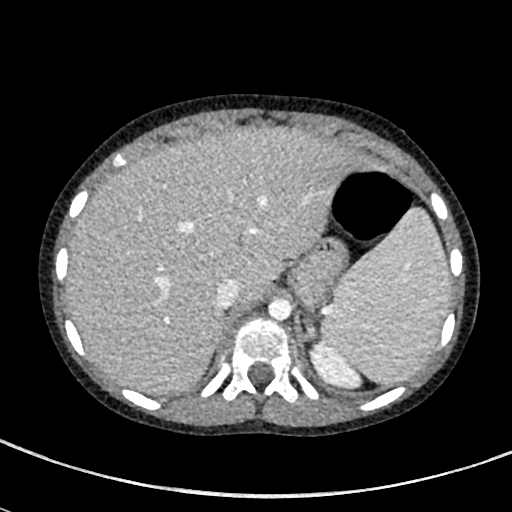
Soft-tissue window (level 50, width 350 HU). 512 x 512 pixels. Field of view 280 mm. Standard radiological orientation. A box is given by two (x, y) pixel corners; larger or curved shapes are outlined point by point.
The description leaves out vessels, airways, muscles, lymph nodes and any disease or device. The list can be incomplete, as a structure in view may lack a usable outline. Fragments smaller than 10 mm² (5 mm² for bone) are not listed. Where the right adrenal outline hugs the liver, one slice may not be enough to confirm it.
Transverse CT slice, male, 6 years old, with contrast.
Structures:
- Liver: outline (264, 125) (308, 130) (375, 156) (388, 166) (349, 167) (337, 178) (323, 211) (317, 241) (275, 280) (281, 291) (275, 299) (250, 299) (225, 311) (224, 323) (207, 367) (190, 389) (181, 393) (153, 394) (121, 383) (89, 354) (68, 298) (67, 273) (72, 234) (82, 213) (105, 182) (144, 158) (205, 134)
- Vertebral canal: (247, 362)-(274, 388)
- Stomach: outline (327, 237) (336, 237) (344, 242) (349, 251) (349, 263) (327, 301) (318, 309) (309, 311) (303, 308) (292, 295) (288, 284) (288, 271) (319, 241)
- Left adrenal: (303, 319)-(316, 341)
- Left kidney: (311, 341)-(361, 388)
- Spleen: outline (414, 206) (428, 214) (443, 249) (449, 279) (447, 312) (435, 345) (412, 374) (401, 381) (376, 382) (320, 337) (321, 323) (334, 309) (334, 291) (343, 275) (382, 241)
- Large bowel: outline (351, 168) (382, 169) (409, 189) (414, 196) (413, 203) (392, 229) (368, 243) (360, 243) (350, 237) (333, 219) (328, 209) (336, 182)
- Bone: (56, 249)-(67, 279); (65, 320)-(83, 354); (70, 192)-(87, 216); (115, 155)-(125, 164); outline (124, 390) (131, 390) (137, 392) (146, 398) (153, 400) (159, 404) (159, 406) (155, 409) (148, 409) (138, 405) (128, 399) (123, 394); outline (223, 364) (228, 365) (228, 373) (224, 377) (219, 386) (211, 394) (203, 396) (201, 394) (203, 390) (217, 375); outline (259, 319) (274, 323) (286, 336) (285, 342) (289, 357) (289, 363) (286, 365) (288, 367) (287, 380) (297, 394) (293, 401) (287, 400) (276, 390) (270, 394) (265, 392) (275, 377) (274, 368) (267, 360) (256, 360) (248, 366) (246, 375) (255, 392) (242, 389) (232, 399) (225, 398) (223, 394) (235, 374) (232, 363) (238, 333) (241, 328); outline (294, 368) (298, 370) (299, 373) (315, 390) (317, 393) (317, 398) (313, 399) (305, 393) (299, 380) (292, 372); outline (399, 387) (402, 387) (404, 389) (401, 394) (385, 405) (367, 410) (361, 407) (383, 394); (432, 194)-(447, 218); (442, 314)-(454, 345); (450, 249)-(461, 275)
- Body surface (skin): outline (229, 93) (323, 98) (379, 114) (402, 129) (422, 149) (459, 200) (473, 231) (479, 255) (477, 314) (463, 351) (448, 376) (432, 394) (409, 411) (380, 424) (331, 435) (181, 435) (134, 423) (108, 409) (76, 380) (61, 358) (40, 302) (38, 259) (48, 215) (62, 188) (101, 143) (138, 116) (175, 102)